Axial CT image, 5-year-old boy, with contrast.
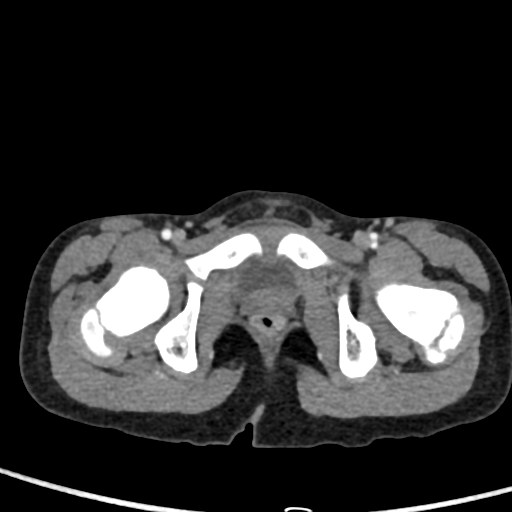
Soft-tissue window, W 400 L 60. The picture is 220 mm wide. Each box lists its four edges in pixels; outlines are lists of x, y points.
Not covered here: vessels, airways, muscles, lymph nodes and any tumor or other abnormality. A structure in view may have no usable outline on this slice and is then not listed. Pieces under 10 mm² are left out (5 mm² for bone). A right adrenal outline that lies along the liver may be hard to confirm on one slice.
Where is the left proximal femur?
Outline (387, 284) (431, 289) (450, 293) (455, 297) (463, 317) (463, 332) (457, 345) (446, 351) (443, 361) (434, 363) (428, 360) (425, 347) (399, 331) (385, 315) (376, 301) (375, 294).
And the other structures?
- Right proximal femur: outline (134, 267) (151, 269) (163, 278) (169, 291) (166, 309) (157, 320) (127, 335) (119, 337) (107, 330) (103, 339) (112, 352) (108, 357) (100, 357) (86, 345) (81, 332) (81, 319) (119, 282) (126, 270)
- Urinary bladder: left=236, top=257, right=298, bottom=300
- Prostate: left=245, top=290, right=289, bottom=312
- Rectum: left=249, top=314, right=286, bottom=337
- Other bones: outline (190, 282) (196, 283) (202, 290) (199, 297) (199, 311) (194, 336) (197, 365) (195, 369) (186, 373) (174, 369) (164, 361) (155, 343) (155, 337) (167, 323) (185, 308) (189, 293) (188, 284); outline (247, 233) (253, 235) (257, 239) (261, 251) (259, 253) (251, 253) (237, 265) (229, 268) (214, 268) (208, 272) (204, 279) (202, 279) (195, 275) (186, 263) (187, 260) (208, 252) (217, 245) (234, 236); left=277, top=233, right=328, bottom=268; left=338, top=294, right=377, bottom=378
- Skin surface: outline (249, 190) (300, 194) (359, 216) (414, 216) (442, 220) (475, 234) (491, 250) (510, 278) (510, 398) (478, 421) (426, 437) (358, 447) (305, 449) (270, 449) (244, 439) (221, 445) (155, 441) (72, 421) (42, 407) (23, 381) (19, 345) (30, 280) (49, 244) (64, 230) (85, 220) (128, 213) (190, 213) (229, 195)